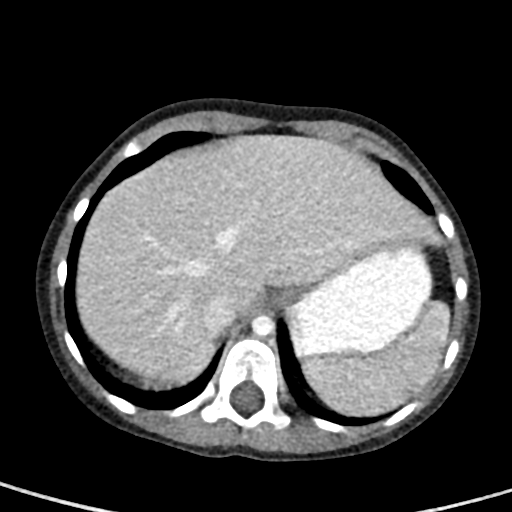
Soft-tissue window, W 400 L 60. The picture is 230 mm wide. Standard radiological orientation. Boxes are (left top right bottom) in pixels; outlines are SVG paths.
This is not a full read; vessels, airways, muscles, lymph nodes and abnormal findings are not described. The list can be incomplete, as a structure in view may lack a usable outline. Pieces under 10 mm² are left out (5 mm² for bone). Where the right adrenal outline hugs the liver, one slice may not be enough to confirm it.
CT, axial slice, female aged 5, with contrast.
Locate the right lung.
Outline M175 132L201 133L205 137L171 149L103 192L83 228L71 281L72 315L81 343L99 368L115 381L141 393L156 395L185 388L213 367L207 382L194 397L180 405L158 409L138 405L112 392L98 380L89 367L70 332L66 316L68 257L77 226L87 212L91 200L115 168L128 158L140 154L162 137Z.
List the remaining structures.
- Liver: outline M249 135L312 138L357 150L378 167L399 194L431 219L442 243H395L354 255L314 281L289 286L268 284L255 304L224 331L207 366L196 377L167 390L129 385L99 364L80 332L75 275L81 243L90 220L114 187L160 159L192 146Z
- Esophagus: (265 289 288 311)
- Left lung: outline M284 362L289 371L291 380L314 405L330 414H334L336 416L354 422L338 423L321 417L307 409L292 392L290 383L285 375L283 368Z; outline M385 163H389L402 170L419 187V189L429 203L430 209L428 211L406 196L387 177L383 167Z
- Stomach: outline M407 243L421 247L431 278V298L411 327L389 345L370 354L298 357L285 316V307L292 295L299 288L327 277L353 258Z
- Spleen: outline M436 299L444 300L449 311L445 347L434 374L413 397L381 414L357 417L332 409L310 386L302 371L301 361L304 358L361 357L381 352L405 335Z
- Bones: (58 261 66 284); (66 334 81 362); (74 199 87 220); (108 396 134 413); (124 143 139 155); outline M210 383L213 385L212 395L203 399L192 410L181 415H172V413L177 408L199 396Z; outline M248 339L261 342L275 357L278 369L276 405L289 419L283 427L277 428L268 421L246 427L227 417H220L214 421H206L202 417V411L214 401L220 389V375L229 351L238 342Z with a hole M244 379H252L262 389L265 397L264 406L246 420L229 403L231 389Z; (315 419 343 431); (386 404 415 425); (439 214 453 237); (444 341 457 367); (456 278 466 299)
- Skin surface: outline M198 98L339 108L371 118L395 133L411 149L455 209L469 239L479 275L477 335L468 363L448 397L427 419L399 439L367 453L328 461L275 462L195 455L138 437L107 423L78 399L62 377L46 343L36 302V267L46 232L72 186L119 135L159 108Z